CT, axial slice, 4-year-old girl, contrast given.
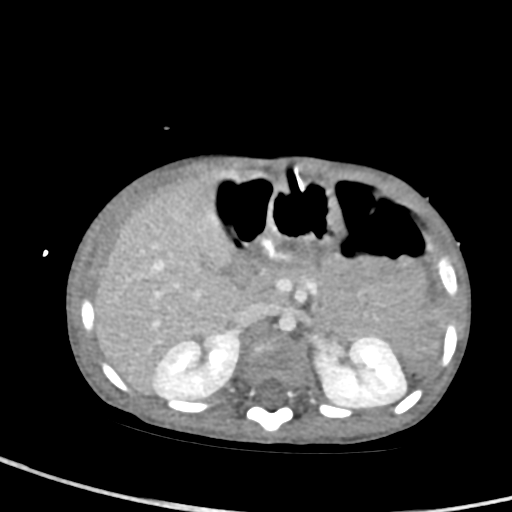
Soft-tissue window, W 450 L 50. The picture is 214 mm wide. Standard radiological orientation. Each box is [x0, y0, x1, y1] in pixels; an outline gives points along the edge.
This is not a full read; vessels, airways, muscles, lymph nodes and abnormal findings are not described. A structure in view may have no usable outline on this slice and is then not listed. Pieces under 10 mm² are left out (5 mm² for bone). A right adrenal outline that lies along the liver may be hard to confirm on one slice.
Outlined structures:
Spinal canal at [254, 377, 286, 409]. Liver: outline 219,169 239,172 238,175 219,179 213,192 217,221 230,257 229,264 220,271 240,290 256,298 240,309 230,325 172,343 151,370 149,380 153,395 141,395 113,368 96,335 94,304 106,258 126,222 148,200 176,183. The stomach is at outline 283,171 314,175 329,185 338,225 338,238 332,245 324,248 291,245 280,241 273,233 268,214 277,185 277,174. The pancreas is at outline 275,263 299,264 310,267 318,274 320,278 321,290 318,291 318,287 313,281 293,278 280,278 275,283 276,287 279,290 286,291 289,294 289,298 283,304 275,304 267,301 262,294 261,278 264,270 269,265. Duodenum at outline 262,238 269,238 285,248 309,251 314,257 314,262 312,264 291,261 271,262 260,274 258,292 247,292 239,287 232,279 235,260 241,251 252,248. Small intestine: outline 326,251 335,252 347,263 431,260 445,307 445,327 437,356 433,359 400,360 391,344 376,334 361,335 350,343 343,342 320,316 327,287 318,258. The large intestine is at outline 252,175 271,176 275,181 266,212 267,231 251,246 233,251 230,249 218,218 215,189 222,179; outline 341,178 373,184 414,209 431,231 434,243 431,255 412,261 342,259 337,252 340,221 329,183; [402, 360, 433, 385]. The right kidney is at outline 215,333 232,333 239,339 237,361 227,381 201,398 168,399 157,394 151,379 163,355 174,344 189,340 200,346 200,361 203,362 206,352 202,343 205,338. The left kidney is at outline 363,337 378,337 389,345 404,375 406,391 399,400 388,405 369,408 341,407 325,396 310,353 315,348 328,349 345,364 350,360 348,353 352,344. The skeleton is at [82, 301, 93, 329]; [103, 364, 127, 390]; [169, 400, 207, 412]; [247, 406, 292, 431]; [320, 404, 350, 417]; [394, 390, 421, 413]; [438, 258, 456, 294]; [443, 325, 456, 365]. Outer skin contour: outline 211,153 268,155 274,160 286,155 314,155 374,167 409,184 439,213 452,232 465,262 471,292 471,319 457,371 442,397 422,419 388,437 356,445 245,444 155,427 116,409 92,389 74,358 66,323 67,280 82,236 101,208 138,176 168,162.